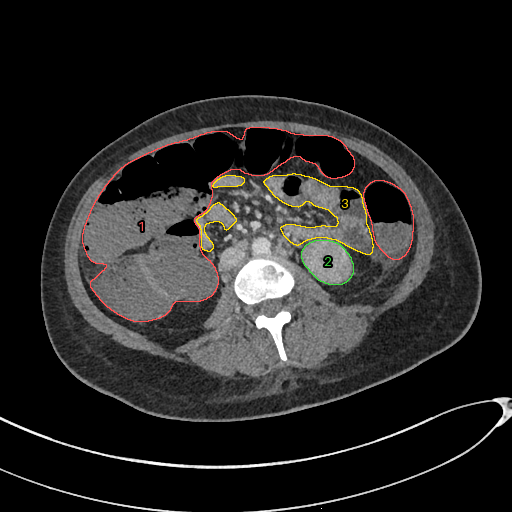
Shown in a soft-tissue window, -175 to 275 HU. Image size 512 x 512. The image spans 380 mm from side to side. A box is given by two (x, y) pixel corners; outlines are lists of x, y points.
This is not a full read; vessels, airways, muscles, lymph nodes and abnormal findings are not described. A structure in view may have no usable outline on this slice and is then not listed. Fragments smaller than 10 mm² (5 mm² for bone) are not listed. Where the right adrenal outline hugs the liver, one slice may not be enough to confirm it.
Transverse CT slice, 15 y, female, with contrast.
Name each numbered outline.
1: large intestine
2: left kidney
3: small intestine
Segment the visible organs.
The large intestine is at outline (249, 127) (332, 136) (346, 146) (353, 156) (354, 167) (345, 176) (330, 178) (314, 163) (294, 156) (264, 175) (251, 175) (239, 169) (221, 174) (211, 183) (212, 197) (207, 209) (194, 219) (199, 228) (200, 249) (217, 272) (218, 284) (213, 294) (200, 301) (176, 301) (165, 315) (148, 321) (127, 319) (107, 307) (90, 287) (90, 281) (106, 265) (91, 261) (82, 243) (84, 225) (104, 186) (125, 164) (157, 148) (211, 131) (227, 131) (241, 139); outline (374, 180) (384, 180) (400, 188) (405, 193) (411, 206) (413, 214) (412, 240) (406, 254) (399, 259) (388, 257) (374, 240) (371, 221) (363, 198) (365, 187). Small intestine: outline (217, 202) (219, 202) (228, 209) (236, 218) (236, 221) (226, 230) (224, 229) (223, 225) (218, 221) (210, 222) (205, 225) (204, 231) (213, 244) (213, 248) (210, 251) (207, 251) (202, 249) (201, 247) (201, 230) (196, 219); (212, 175)-(244, 187); outline (292, 173) (315, 178) (330, 186) (353, 187) (359, 191) (372, 238) (373, 247) (370, 254) (326, 237) (308, 239) (296, 245) (283, 235) (280, 227) (285, 224) (314, 227) (335, 226) (338, 222) (327, 209) (308, 201) (298, 207) (282, 202) (263, 182) (272, 175). Left kidney at (301, 240)-(353, 284). Bones: (234, 259)-(293, 304); outline (281, 311) (287, 311) (290, 314) (289, 321) (281, 327) (281, 342) (285, 352) (285, 360) (283, 360) (280, 357) (274, 339) (269, 330) (265, 327) (258, 328) (255, 323) (256, 318) (260, 315) (264, 315) (266, 317) (271, 318). Skin surface: outline (224, 96) (278, 96) (342, 110) (385, 130) (432, 169) (461, 211) (479, 259) (479, 305) (471, 325) (460, 339) (412, 369) (346, 397) (281, 415) (234, 421) (184, 421) (151, 415) (94, 389) (65, 366) (50, 341) (40, 293) (44, 243) (64, 191) (92, 157) (144, 121) (184, 104).